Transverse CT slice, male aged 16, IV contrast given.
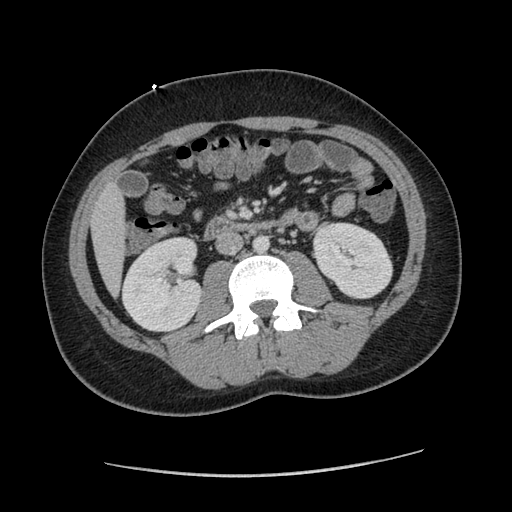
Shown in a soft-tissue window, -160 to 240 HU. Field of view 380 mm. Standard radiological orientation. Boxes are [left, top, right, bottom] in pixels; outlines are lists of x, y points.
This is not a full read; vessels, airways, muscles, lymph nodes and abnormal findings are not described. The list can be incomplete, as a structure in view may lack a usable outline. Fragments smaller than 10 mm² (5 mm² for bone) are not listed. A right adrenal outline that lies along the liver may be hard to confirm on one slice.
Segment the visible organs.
The liver is at outline 111,181 121,192 124,206 124,257 117,297 110,293 103,279 90,232 90,218 94,205 105,185. Gallbladder: [117, 171, 147, 195]. Right kidney at outline 178,237 191,240 195,246 194,266 189,277 199,286 197,306 191,317 174,329 150,329 137,322 126,308 123,301 124,280 133,263 145,251 160,242. Large intestine at [126, 215, 180, 255]; [359, 177, 395, 223]. Small intestine: [146, 182, 185, 215]; outline 201,136 238,136 247,143 260,137 271,139 283,136 292,143 306,138 319,144 331,138 366,158 373,165 374,179 357,193 353,209 340,217 332,212 331,207 337,198 354,191 352,171 343,172 322,164 304,173 293,173 286,166 286,151 267,155 267,166 260,174 255,173 246,181 233,175 227,189 217,190 214,187 216,175 212,171 204,173 195,163 187,169 174,154 176,146 186,145; [193, 209, 201, 221]; [295, 210, 318, 232]. Duodenum: [205, 217, 285, 238]. Left kidney at outline 330,223 353,224 380,240 389,258 391,272 388,282 379,291 364,298 350,297 321,270 314,255 313,242 319,230. The bones are at outline 253,256 270,256 283,262 292,276 290,299 314,311 298,309 297,315 301,327 279,330 274,327 274,321 279,316 273,314 278,302 272,298 256,299 249,305 257,316 252,321 257,326 255,333 243,335 238,339 232,321 206,331 211,323 226,316 233,309 230,277 241,261. Skin surface: outline 261,68 308,74 351,92 400,129 430,160 447,188 459,229 461,287 453,323 438,348 418,367 386,385 355,395 329,398 267,395 223,411 185,416 145,413 112,403 90,390 70,370 50,325 42,283 42,245 56,198 93,136 129,102 156,86 177,80.